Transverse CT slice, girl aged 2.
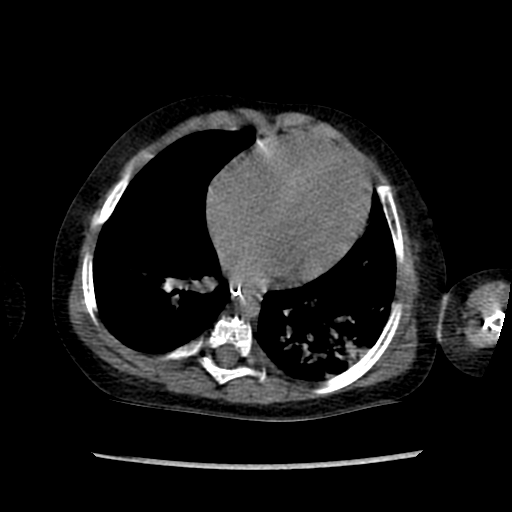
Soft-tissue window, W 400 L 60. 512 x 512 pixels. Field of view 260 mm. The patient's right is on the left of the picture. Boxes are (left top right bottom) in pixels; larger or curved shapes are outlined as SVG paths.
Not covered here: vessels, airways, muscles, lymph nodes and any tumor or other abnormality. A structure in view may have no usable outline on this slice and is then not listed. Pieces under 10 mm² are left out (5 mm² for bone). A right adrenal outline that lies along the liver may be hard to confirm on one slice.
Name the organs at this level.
Spinal canal, right lung, left lung, heart and esophagus.
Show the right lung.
Outline M206 130L249 135V144L211 178L205 192V227L217 257L219 275H203L198 279L167 275L159 287L170 295L167 301L176 308L180 305V291L210 294L223 283L227 286L229 299L211 324L188 341L167 351H140L115 336L98 309L94 291V253L98 238L135 176L177 140Z; 53.6 cm².
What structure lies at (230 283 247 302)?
Esophagus.
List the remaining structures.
- Spinal canal: outline M225 344L233 346L238 352V360L234 364L229 366H222L215 359L217 349Z
- Left lung: outline M374 195L381 204L395 254V292L387 320L370 347H357L351 342L345 345L347 367L340 373H327L318 380L291 377L270 360L255 338L263 297L270 290L300 286L340 260L363 232Z; 35.1 cm²
- Heart: outline M280 132L323 136L354 153L371 176L370 208L354 243L326 271L300 285L253 290L242 281L229 282L220 268L206 224L207 193L213 178L228 162L257 140Z; 52.9 cm²
- Bones: outline M86 257V266H89L91 263V280L95 301V306L91 309L93 317L88 311L84 301V291L82 287V271Z; outline M126 177V184L110 214L104 221L95 222L100 215V212L108 197L115 187Z; (168 342 199 357); outline M204 358H208L214 366L221 369L236 370L239 368H248L252 371L256 370L259 372H263L264 377L261 381H259V378L257 376L251 373H247L233 377L221 383L217 379V377L213 375L205 367L203 363Z; outline M235 317L242 322L243 325L249 327L250 342L249 349L245 355L242 353V349L236 345L233 340L229 338L223 343H220L215 346L210 341V339L213 336V332L216 328V325L220 320L230 322Z; outline M394 311L396 313L399 312L397 325L387 346L376 361L359 377L347 385L328 392H318V390L327 387L328 382L331 379L345 372L356 364L376 344Z; outline M380 186H386L388 188V191L391 195L395 207V213L397 216L402 239L401 258L397 253L394 244L393 232L384 213L385 206L382 197L378 191V188Z; (483 309 503 332)
- Skin surface: outline M1 274L7 275L12 278L19 285L23 293L24 310L20 318L18 319H14L10 315L1 297V294L5 296L9 306L13 311H15L18 308L17 294L13 287L6 280L1 278Z; outline M211 94L334 108L364 123L392 148L425 202L449 273L462 277L487 269L510 272V302L495 345L482 369L466 373L446 361H439L415 390L398 401L300 421L234 419L124 403L106 394L81 371L64 347L52 313L54 249L66 212L98 161L132 125L177 100Z